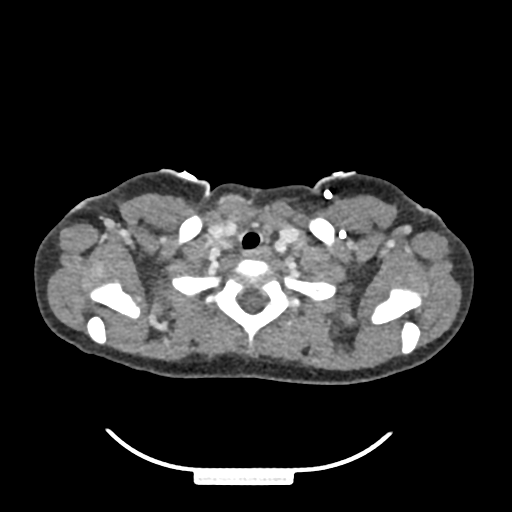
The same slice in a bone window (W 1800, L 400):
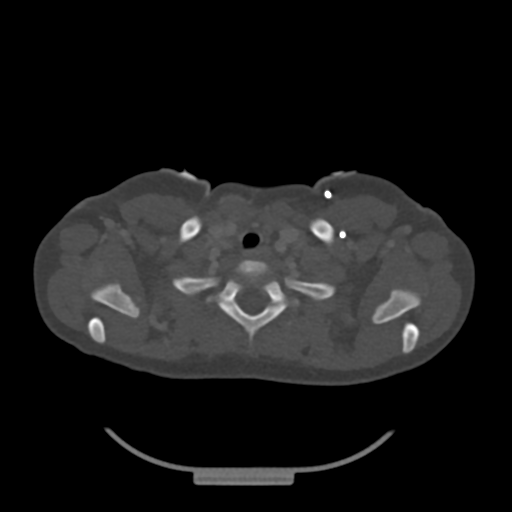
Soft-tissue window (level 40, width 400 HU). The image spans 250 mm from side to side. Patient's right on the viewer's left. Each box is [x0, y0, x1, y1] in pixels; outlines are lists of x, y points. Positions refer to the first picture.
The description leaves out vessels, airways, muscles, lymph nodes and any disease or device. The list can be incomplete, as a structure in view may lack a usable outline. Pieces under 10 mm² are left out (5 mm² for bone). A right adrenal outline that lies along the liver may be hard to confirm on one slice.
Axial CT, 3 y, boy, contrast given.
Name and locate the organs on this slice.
[{"structure": "spinal canal", "location": ["[236, 286, 268, 313]"]},
{"structure": "esophagus", "location": ["[244, 246, 272, 261]"]},
{"structure": "bones", "location": ["[88, 318, 105, 342]", "outline 107,284 117,284 122,291 129,296 139,310 137,316 131,317 92,298 91,295 93,291", "[173, 276, 217, 294]", "[180, 216, 201, 241]", "outline 230,280 240,285 241,287 235,296 235,301 250,315 259,313 269,303 270,298 263,288 271,281 278,283 288,301 288,304 282,312 250,336 241,324 223,311 213,299 209,299 220,292", "[238, 260, 266, 277]", "outline 288,277 304,282 324,282 332,286 334,292 331,296 325,299 315,299 289,287 285,282 286,278", "[310, 218, 333, 243]", "outline 393,290 407,290 415,293 419,298 419,304 393,319 382,323 374,322 372,316 376,308 389,297", "[402, 323, 419, 352]"]},
{"structure": "skin surface", "location": ["outline 156,170 165,170 177,178 211,189 222,184 257,187 301,184 314,190 325,182 354,174 384,180 434,212 467,249 473,266 473,292 465,318 457,332 426,361 386,377 345,385 310,385 242,377 166,377 83,351 57,335 42,316 34,287 34,264 40,245 62,217 80,202 135,176"]}]